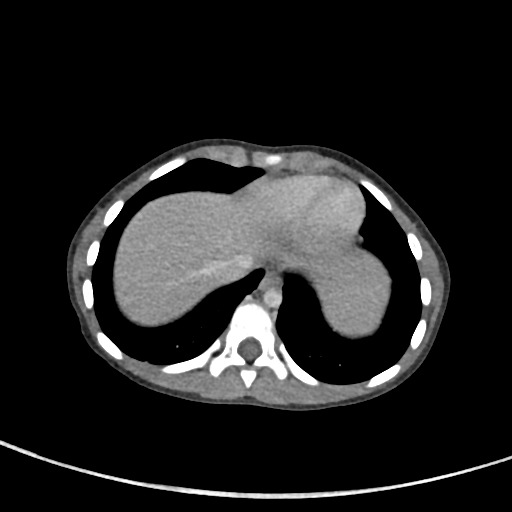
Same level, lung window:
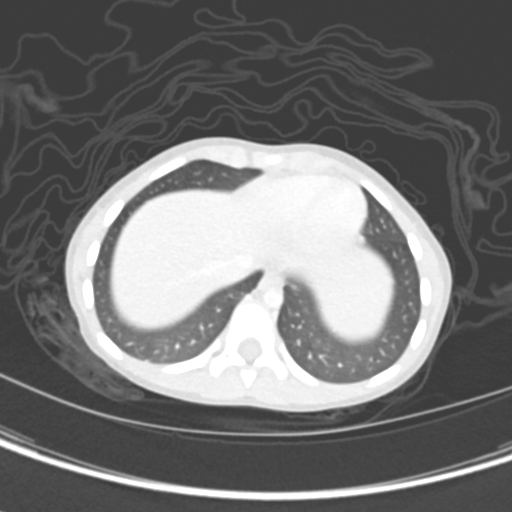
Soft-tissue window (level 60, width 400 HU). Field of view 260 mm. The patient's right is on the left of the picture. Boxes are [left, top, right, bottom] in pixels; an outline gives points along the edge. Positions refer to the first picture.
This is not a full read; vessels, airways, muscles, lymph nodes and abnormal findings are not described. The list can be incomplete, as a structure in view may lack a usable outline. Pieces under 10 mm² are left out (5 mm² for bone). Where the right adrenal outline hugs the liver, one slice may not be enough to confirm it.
Transverse CT slice, 4-year-old girl, contrast given.
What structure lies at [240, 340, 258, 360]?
Vertebral canal.
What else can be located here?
Right lung: outline 201,159 233,168 256,168 260,173 231,191 172,191 153,197 136,209 119,234 111,262 111,297 117,313 136,328 164,328 186,317 221,288 235,284 256,271 261,271 262,275 255,287 233,308 221,332 200,353 182,361 153,363 129,355 104,332 94,307 94,265 106,232 132,197 169,172
Liver: outline 192,192 245,195 262,233 290,252 319,258 334,258 352,250 368,253 389,278 386,303 383,305 360,292 337,291 320,295 306,267 269,257 251,270 237,264 224,266 220,271 222,282 219,285 165,322 143,324 134,321 118,303 114,285 115,262 124,233 150,202 171,194
Heart: outline 298,174 341,177 359,189 365,214 348,250 331,256 299,253 273,241 261,228 252,203 255,191 270,180
Esophagus: [260, 272, 279, 288]
Left lung: outline 365,190 393,217 405,235 419,275 421,308 409,342 393,364 360,381 331,383 311,375 294,360 276,322 284,301 286,279 294,278 311,291 321,321 334,336 346,342 363,342 382,329 392,303 394,278 385,261 366,245 362,234 368,215
Spleen: [323, 294, 382, 335]
Bone: [82, 280, 93, 307]; [86, 241, 99, 265]; [97, 333, 121, 359]; [104, 201, 123, 225]; [150, 159, 183, 179]; outline 217,340 219,341 219,346 210,353 206,362 202,366 178,373 168,373 163,370 167,366 191,360 203,354; outline 247,304 254,304 260,307 269,317 271,322 270,330 274,338 273,350 286,371 286,375 282,379 269,366 257,366 254,364 256,359 262,354 262,347 260,342 251,335 241,340 237,346 236,351 244,361 242,365 230,364 216,376 210,372 212,361 226,347 226,336 230,330 234,314 240,306; [241, 370, 255, 386]; [266, 156, 279, 163]; outline 281,345 283,345 285,351 290,358 317,382 315,384 306,383 292,373 283,353 280,350; outline 363,181 366,181 376,187 386,197 391,208 388,208 381,203 362,183; [368, 365, 399, 386]; [408, 234, 422, 259]; [411, 320, 425, 348]; [421, 278, 431, 304]
Body surface (skin): outline 212,139 269,146 312,145 342,152 383,179 424,223 445,257 449,292 431,347 404,380 369,399 322,409 290,410 205,403 141,385 113,367 91,347 72,304 67,282 67,256 76,230 95,204 128,175 169,150